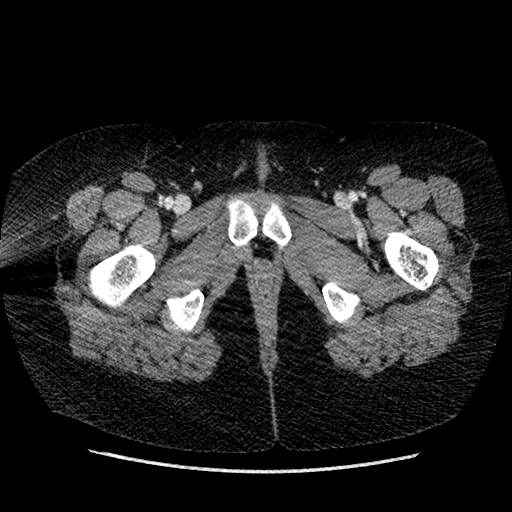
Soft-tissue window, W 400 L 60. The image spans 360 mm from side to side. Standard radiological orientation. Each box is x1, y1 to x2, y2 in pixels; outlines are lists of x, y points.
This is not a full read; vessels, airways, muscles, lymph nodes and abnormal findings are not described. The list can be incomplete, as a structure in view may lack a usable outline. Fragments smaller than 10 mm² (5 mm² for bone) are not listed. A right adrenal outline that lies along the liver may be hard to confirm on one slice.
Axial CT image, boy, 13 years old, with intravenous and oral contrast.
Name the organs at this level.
Right proximal femur, prostate, rectum and left proximal femur.
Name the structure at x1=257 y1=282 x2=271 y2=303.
Rectum.
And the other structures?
Right proximal femur: outline [131, 246, 139, 246, 151, 254, 154, 260, 153, 270, 119, 304, 115, 306, 109, 305, 101, 301, 93, 293, 90, 283, 91, 272, 102, 261]; 12.5 cm²
Prostate: x1=252 y1=259 x2=274 y2=279; 1.8 cm²
Left proximal femur: x1=385 y1=233 x2=437 y2=289; 9.7 cm²
Other bones: x1=167 y1=289 x2=204 y2=330; x1=228 y1=200 x2=257 y2=245; x1=263 y1=204 x2=291 y2=246; x1=322 y1=282 x2=359 y2=321
Skin surface: outline [232, 120, 310, 122, 339, 133, 373, 122, 434, 122, 468, 132, 485, 145, 510, 217, 510, 294, 487, 363, 466, 400, 446, 423, 402, 439, 351, 449, 304, 452, 274, 447, 258, 453, 213, 455, 160, 449, 115, 437, 61, 415, 45, 400, 20, 354, 1, 294, 1, 217, 18, 169, 59, 140, 93, 128, 147, 124, 175, 136, 184, 136, 202, 126]